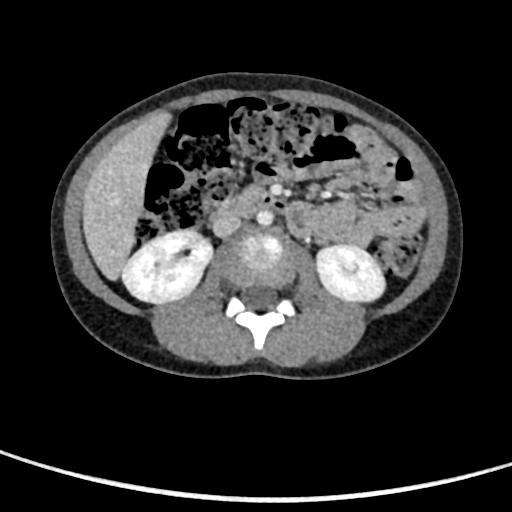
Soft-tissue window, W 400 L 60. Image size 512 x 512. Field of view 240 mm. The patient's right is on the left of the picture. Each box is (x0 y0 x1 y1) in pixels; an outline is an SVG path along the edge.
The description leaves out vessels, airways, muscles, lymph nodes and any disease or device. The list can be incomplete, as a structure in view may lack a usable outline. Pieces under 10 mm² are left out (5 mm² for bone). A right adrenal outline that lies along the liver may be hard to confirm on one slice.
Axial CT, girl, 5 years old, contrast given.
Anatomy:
| Organ or tissue | Where |
|---|---|
| Liver | outline M162 113L169 116L145 169L133 223L132 245L117 277L111 280L96 264L88 246L82 222L84 188L94 168L119 139L138 124Z |
| Right kidney | outline M180 230L200 234L212 247V256L195 288L179 299L163 303L147 302L135 297L123 280L122 268L125 263L147 242Z |
| Large bowel | outline M248 95L332 110L343 114L347 125L338 133L318 132L301 150L289 155L273 159H238L241 181L237 190L213 206L201 226L173 228L136 244L135 226L148 169L162 134L174 115L187 106Z; (373 232 422 279) |
| Duodenum | outline M254 195H268L275 197L285 203L287 208L283 213H280L272 208L265 207L258 210L249 217H245L233 211H224L217 215H213L212 213L219 206Z |
| Pancreas | (239 184 264 197) |
| Small bowel | outline M356 122L378 132L409 160L427 206L426 223L418 229L374 239L365 245L347 241L321 245L310 237L295 236L285 222L293 201L331 200L342 203L355 197L340 186L297 180L265 183L254 175V165L290 158L303 152L319 135L342 134Z |
| Left kidney | outline M335 245H353L373 257L385 281V287L379 297L370 301H352L336 297L326 289L318 274L316 256L320 250Z |
| Bone | outline M233 298L241 302L244 307V312L248 311L257 316H263L270 312L277 313V307L283 301L289 302L293 309V314L288 315L284 313V321L280 324L272 326L268 330L262 347L258 349L254 345V337L251 331L235 320L237 314L235 313L229 316L226 313L228 306Z; (247 238 258 250); (262 237 281 259) |
| Body surface (skin) | outline M224 72L286 73L337 84L399 115L437 152L452 178L459 199L463 227L461 270L455 294L443 319L414 349L379 367L330 379H287L263 375L188 377L160 371L116 353L93 337L75 317L58 283L50 240L52 203L69 162L96 130L129 106L181 82Z |